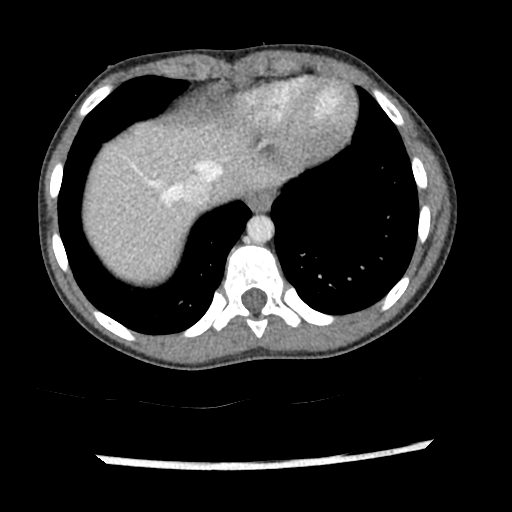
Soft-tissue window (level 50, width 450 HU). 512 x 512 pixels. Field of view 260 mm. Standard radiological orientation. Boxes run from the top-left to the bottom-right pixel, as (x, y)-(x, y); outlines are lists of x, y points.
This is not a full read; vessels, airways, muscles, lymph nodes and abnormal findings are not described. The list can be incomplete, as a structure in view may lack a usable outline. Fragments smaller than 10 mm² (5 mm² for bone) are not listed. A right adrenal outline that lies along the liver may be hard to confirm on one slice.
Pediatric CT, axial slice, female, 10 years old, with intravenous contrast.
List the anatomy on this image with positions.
| Label | Position |
|---|---|
| Right lung | outline (141, 76) (182, 80) (186, 87) (158, 113) (136, 119) (101, 141) (91, 158) (81, 189) (79, 225) (100, 266) (131, 292) (164, 288) (181, 267) (190, 235) (203, 216) (234, 202) (244, 204) (250, 212) (243, 230) (225, 256) (223, 273) (205, 312) (188, 327) (172, 333) (143, 333) (101, 311) (86, 296) (74, 276) (58, 221) (58, 197) (64, 167) (84, 119) (117, 88) |
| Liver | outline (174, 111) (188, 111) (226, 126) (271, 162) (298, 173) (271, 191) (257, 191) (213, 207) (211, 183) (199, 174) (188, 175) (184, 181) (185, 199) (200, 213) (189, 227) (174, 271) (156, 285) (142, 286) (114, 273) (92, 247) (83, 225) (84, 195) (93, 162) (109, 141) (137, 123) (150, 122) |
| Heart | outline (308, 73) (328, 74) (348, 81) (357, 94) (358, 111) (349, 143) (327, 160) (307, 169) (281, 166) (234, 128) (197, 112) (190, 102) (194, 90) (215, 82) |
| Vertebral canal | (243, 290)-(265, 309) |
| Esophagus | outline (258, 193) (268, 193) (271, 195) (270, 206) (267, 211) (262, 213) (255, 213) (248, 206) (248, 200) (253, 195) |
| Left lung | outline (359, 89) (377, 103) (401, 139) (417, 192) (417, 231) (405, 270) (382, 296) (355, 311) (325, 313) (311, 307) (298, 294) (282, 268) (276, 250) (272, 205) (288, 186) (352, 144) (360, 117) |
| Bone | (49, 164)-(62, 197); (52, 234)-(67, 270); (80, 86)-(109, 115); outline (94, 312) (99, 312) (122, 325) (131, 334) (133, 339) (128, 340) (105, 328) (96, 319); outline (246, 246) (264, 248) (272, 255) (283, 285) (280, 300) (286, 307) (289, 306) (284, 295) (292, 288) (310, 308) (330, 316) (331, 322) (326, 325) (312, 324) (298, 314) (299, 322) (292, 326) (277, 314) (263, 314) (267, 294) (258, 287) (251, 287) (240, 297) (249, 313) (246, 316) (236, 314) (219, 330) (211, 325) (196, 336) (186, 336) (185, 332) (206, 313) (216, 292) (222, 295) (226, 306) (229, 303) (224, 287) (229, 259) (237, 249); (247, 319)-(267, 337); (374, 91)-(403, 124); (383, 278)-(408, 309); (412, 158)-(427, 187); (418, 206)-(430, 241) |
| Body surface (skin) | outline (267, 44) (313, 44) (347, 52) (368, 65) (420, 116) (445, 156) (455, 187) (455, 231) (447, 258) (427, 294) (401, 322) (383, 335) (345, 353) (310, 359) (259, 359) (206, 369) (169, 368) (132, 357) (97, 338) (71, 314) (46, 269) (40, 242) (39, 186) (50, 144) (85, 89) (102, 72) (119, 62) (176, 50) (223, 50) |